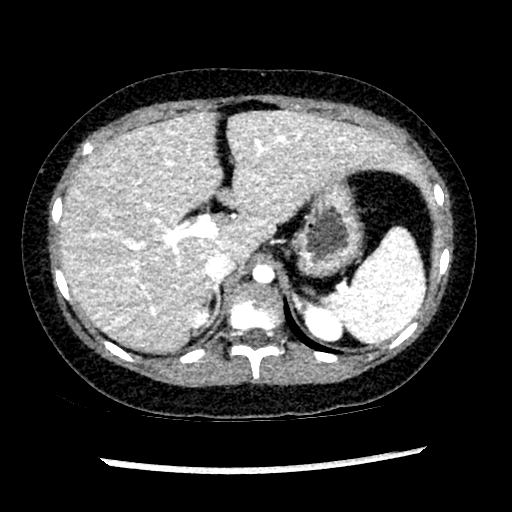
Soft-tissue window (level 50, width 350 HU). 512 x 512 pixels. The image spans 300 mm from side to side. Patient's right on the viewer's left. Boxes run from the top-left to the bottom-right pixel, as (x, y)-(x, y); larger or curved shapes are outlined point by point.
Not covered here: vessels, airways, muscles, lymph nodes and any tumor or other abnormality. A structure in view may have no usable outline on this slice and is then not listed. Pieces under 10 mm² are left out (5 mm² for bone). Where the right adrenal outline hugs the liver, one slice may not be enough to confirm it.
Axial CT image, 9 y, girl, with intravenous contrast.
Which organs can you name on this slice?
Spinal canal, left lung, liver, spleen, stomach, right adrenal gland, left adrenal gland, right kidney and left kidney.
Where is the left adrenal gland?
At (292, 292)-(306, 313).
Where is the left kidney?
At (303, 304)-(342, 341).
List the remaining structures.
- Spinal canal: (243, 326)-(266, 348)
- Left lung: outline (287, 315) (290, 316) (290, 318) (299, 329) (299, 331) (306, 338) (319, 345) (320, 347) (315, 348) (305, 343) (293, 331)
- Liver: outline (254, 111) (289, 112) (351, 124) (387, 140) (415, 161) (429, 182) (439, 223) (439, 251) (431, 289) (433, 222) (422, 190) (413, 181) (393, 171) (359, 170) (322, 184) (287, 219) (275, 226) (273, 234) (258, 245) (245, 262) (237, 263) (223, 254) (212, 255) (204, 265) (211, 281) (209, 290) (202, 303) (189, 315) (188, 338) (182, 346) (166, 352) (148, 352) (113, 339) (84, 311) (72, 291) (64, 266) (62, 215) (68, 190) (77, 173) (100, 149) (137, 128) (187, 114) (216, 112) (219, 115) (214, 148) (222, 172) (221, 185) (228, 188) (232, 184) (235, 159) (228, 142) (227, 120) (234, 114)
- Spleen: (302, 286)-(314, 295); outline (393, 226) (404, 228) (415, 242) (425, 274) (425, 294) (421, 306) (407, 324) (382, 341) (367, 343) (353, 335) (320, 299) (336, 291) (346, 291) (357, 269)
- Stomach: outline (340, 178) (345, 178) (348, 182) (362, 225) (361, 248) (351, 262) (330, 275) (305, 275) (297, 267) (296, 241) (320, 189)
- Right adrenal gland: outline (215, 283) (218, 284) (220, 290) (220, 304) (218, 312) (213, 321) (206, 329) (199, 334) (192, 336) (191, 335) (194, 331) (198, 331) (208, 321) (215, 310) (216, 295) (214, 292) (210, 304) (209, 306) (207, 306) (210, 291)
- Right kidney: (191, 308)-(208, 328)
- Bones: (51, 198)-(62, 222); (55, 270)-(69, 298); (83, 143)-(92, 153); (104, 342)-(132, 361); (180, 349)-(204, 363); (231, 300)-(275, 329); outline (238, 345) (247, 346) (253, 350) (264, 348) (267, 346) (273, 346) (281, 352) (277, 355) (264, 356) (260, 360) (258, 376) (255, 378) (252, 373) (252, 368) (248, 357) (241, 354) (232, 354) (231, 349) (234, 346); (314, 352)-(336, 362); (390, 323)-(416, 347); (433, 185)-(444, 205); (439, 249)-(449, 273)
- Skin surface: outline (197, 68) (315, 70) (361, 80) (411, 109) (440, 139) (459, 167) (471, 197) (477, 235) (469, 291) (455, 322) (435, 352) (405, 383) (388, 395) (364, 405) (307, 417) (286, 416) (258, 421) (161, 417) (122, 405) (99, 392) (65, 361) (46, 334) (26, 286) (21, 245) (26, 203) (44, 160) (59, 139) (87, 111) (109, 95) (145, 78)